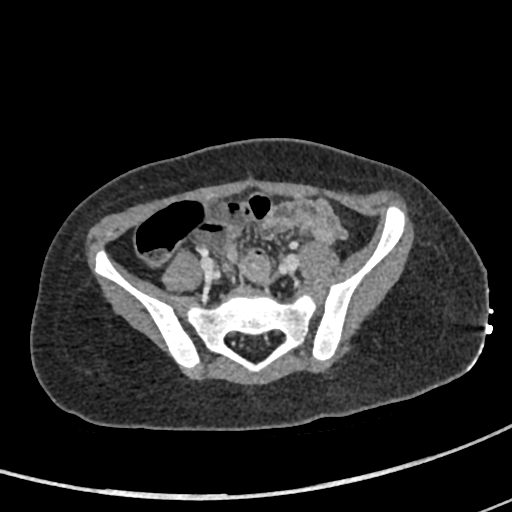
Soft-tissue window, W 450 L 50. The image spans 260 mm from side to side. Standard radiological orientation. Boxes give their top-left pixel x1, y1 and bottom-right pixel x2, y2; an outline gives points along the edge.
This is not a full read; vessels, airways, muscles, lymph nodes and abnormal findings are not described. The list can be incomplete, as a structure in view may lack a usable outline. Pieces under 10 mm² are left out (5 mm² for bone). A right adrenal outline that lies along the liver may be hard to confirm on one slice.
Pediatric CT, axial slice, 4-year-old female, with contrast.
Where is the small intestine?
Outline [253, 192, 267, 195, 275, 205, 325, 198, 348, 236, 326, 244, 311, 235, 301, 235, 301, 226, 296, 224, 269, 240, 262, 237, 254, 221, 248, 222, 241, 235, 233, 240, 237, 255, 241, 257, 249, 249, 259, 246, 273, 271, 267, 285, 252, 283, 234, 263, 192, 235, 205, 218, 205, 200, 217, 198, 223, 203, 245, 201]; 17.1 cm².
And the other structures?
- Large intestine: outline [182, 199, 194, 200, 202, 205, 204, 211, 202, 221, 179, 244, 165, 263, 159, 266, 150, 266, 144, 263, 137, 255, 134, 246, 134, 232, 137, 226, 159, 208]; 7.8 cm²
- Bones: outline [100, 251, 103, 251, 113, 268, 131, 286, 163, 302, 172, 309, 181, 328, 193, 344, 198, 357, 196, 364, 192, 367, 186, 367, 179, 363, 169, 350, 157, 324, 143, 303, 124, 287, 95, 270, 96, 255]; outline [304, 295, 312, 300, 315, 308, 307, 321, 307, 330, 302, 341, 257, 371, 210, 349, 188, 319, 191, 308, 215, 310, 236, 297, 266, 297, 281, 305, 292, 305] with a hole [270, 329, 280, 329, 286, 335, 286, 340, 256, 364, 239, 356, 223, 342, 228, 332, 256, 334]; outline [391, 207, 397, 208, 404, 216, 401, 235, 394, 246, 361, 278, 354, 288, 346, 308, 340, 338, 332, 355, 323, 360, 318, 359, 313, 354, 314, 340, 325, 311, 325, 302, 331, 291, 330, 288, 344, 283, 356, 274, 373, 255, 382, 236, 386, 213]
- Skin surface: outline [263, 137, 309, 140, 388, 164, 419, 180, 441, 201, 473, 244, 487, 275, 489, 329, 474, 364, 454, 381, 412, 399, 354, 415, 280, 429, 123, 429, 94, 425, 63, 410, 48, 396, 34, 372, 30, 328, 44, 259, 65, 219, 90, 194, 129, 170, 220, 143]